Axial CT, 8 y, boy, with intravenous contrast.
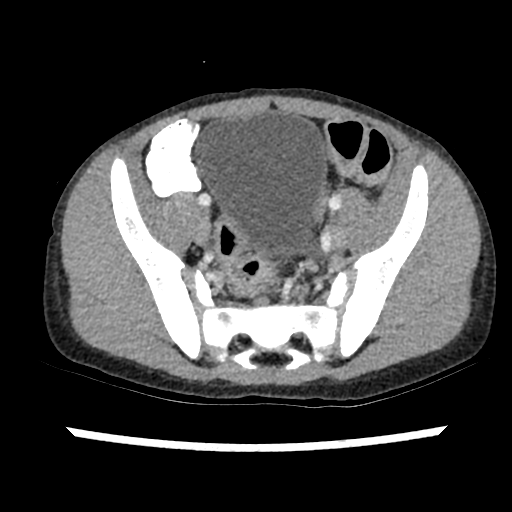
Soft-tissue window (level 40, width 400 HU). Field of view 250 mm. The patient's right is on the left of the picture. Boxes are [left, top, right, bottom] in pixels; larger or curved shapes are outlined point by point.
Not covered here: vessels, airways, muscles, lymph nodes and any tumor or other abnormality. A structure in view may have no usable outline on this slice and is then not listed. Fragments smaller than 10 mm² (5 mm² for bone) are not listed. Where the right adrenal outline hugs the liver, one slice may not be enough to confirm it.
Anatomy:
- Small bowel: outline 181,118 190,118 199,123 199,133 191,147 190,154 200,179 200,188 198,191 180,191 170,197 163,197 152,189 146,170 146,155 154,135
- Bladder: outline 269,110 287,112 311,122 317,128 323,145 325,171 311,237 305,249 290,255 270,255 249,244 204,183 196,161 199,136 211,122
- Large bowel: outline 221,216 231,224 252,250 264,256 272,264 275,275 269,288 262,294 252,298 241,298 235,297 230,291 213,247 213,224; [316, 183, 330, 223]; outline 348,118 355,118 376,127 391,144 393,151 391,168 386,180 379,187 368,187 351,177 342,175 328,152 324,125 329,120 340,121
- Bone: outline 117,158 126,166 139,214 150,235 174,253 184,265 180,276 199,326 200,346 194,358 184,352 168,333 149,284 117,227 110,182 111,167; outline 197,270 209,287 214,308 243,310 269,306 328,307 332,284 340,272 344,273 347,289 343,301 333,307 337,319 333,342 315,348 303,331 296,331 284,343 271,348 258,344 243,332 234,334 224,348 206,343 202,329 203,313 213,307 204,305 196,295; [234, 349, 255, 368]; [286, 349, 309, 369]; outline 418,165 423,167 428,180 428,205 423,229 395,276 375,325 359,346 345,356 340,347 340,329 345,305 353,293 358,271 354,264 364,254 381,247 395,231 407,201 412,173
- Body surface (skin): outline 249,88 310,88 343,96 422,131 454,157 483,204 496,258 493,318 487,338 475,355 435,376 381,395 349,401 322,401 259,397 210,399 179,395 112,377 75,363 57,350 48,334 43,313 44,262 54,210 72,174 109,137 156,112 197,96